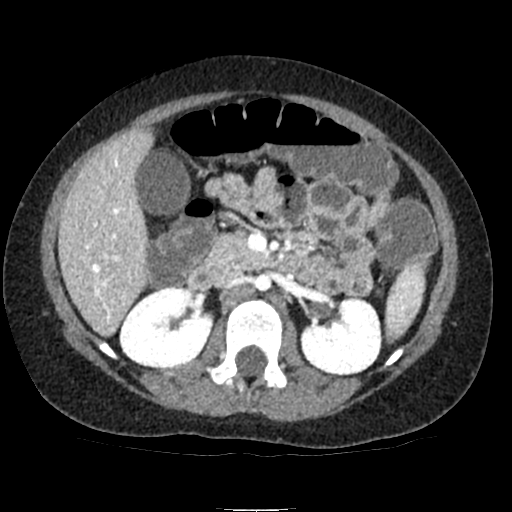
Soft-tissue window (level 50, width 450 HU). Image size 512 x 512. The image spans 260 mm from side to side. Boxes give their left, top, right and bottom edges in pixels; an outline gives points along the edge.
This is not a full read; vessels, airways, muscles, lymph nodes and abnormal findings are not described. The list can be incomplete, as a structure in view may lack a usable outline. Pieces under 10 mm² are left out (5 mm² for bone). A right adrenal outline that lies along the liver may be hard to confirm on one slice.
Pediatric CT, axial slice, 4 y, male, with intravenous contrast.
Outlined structures:
Liver at outline (141, 128) (153, 131) (151, 145) (131, 174) (133, 192) (146, 227) (143, 256) (146, 283) (117, 328) (104, 336) (86, 321) (68, 291) (59, 256) (61, 216) (68, 193) (88, 161) (116, 138). The right kidney is at outline (167, 288) (182, 288) (196, 294) (194, 302) (169, 323) (169, 328) (174, 329) (184, 320) (208, 312) (212, 316) (209, 332) (199, 352) (186, 362) (163, 367) (138, 363) (122, 349) (122, 324) (138, 302). The gallbladder is at outline (153, 151) (167, 152) (175, 156) (183, 164) (189, 176) (189, 195) (184, 204) (173, 213) (152, 213) (140, 204) (136, 196) (133, 184) (134, 171) (141, 159). Large intestine: outline (199, 196) (211, 199) (215, 207) (215, 234) (204, 256) (187, 273) (182, 284) (157, 289) (148, 287) (145, 253) (149, 239) (156, 237) (161, 228) (176, 216) (188, 201); outline (260, 96) (305, 104) (380, 143) (395, 161) (397, 181) (384, 192) (362, 193) (335, 179) (296, 173) (266, 151) (244, 161) (196, 159) (181, 151) (170, 137) (170, 126) (180, 114) (226, 102) (247, 102); outline (403, 198) (413, 198) (428, 208) (435, 225) (438, 243) (427, 271) (421, 261) (415, 261) (392, 277) (385, 273) (380, 263) (375, 246) (375, 230) (383, 212) (391, 204). Duodenum: left=188, top=266, right=217, bottom=288; left=271, top=257, right=309, bottom=281. Small intestine: outline (265, 166) (273, 166) (279, 174) (288, 172) (308, 184) (315, 180) (337, 182) (362, 195) (369, 203) (381, 194) (390, 195) (391, 200) (379, 214) (375, 226) (365, 234) (375, 251) (375, 258) (370, 264) (372, 285) (367, 295) (330, 295) (316, 288) (311, 277) (311, 257) (321, 254) (335, 265) (340, 251) (304, 223) (284, 229) (266, 229) (205, 191) (206, 181) (219, 177) (225, 171) (239, 174) (250, 185) (258, 170). Pancreas: left=206, top=233, right=263, bottom=271. Spinal canal: left=235, top=346, right=267, bottom=374. The left kidney is at outline (349, 298) (363, 300) (374, 310) (380, 327) (379, 350) (373, 361) (360, 371) (345, 374) (324, 371) (306, 357) (301, 346) (302, 334) (309, 326) (329, 328) (333, 322) (338, 322) (340, 304). Spleen at left=386, top=263, right=424, bottom=341. Skeleton: left=100, top=343, right=115, bottom=357; outline (252, 300) (260, 300) (271, 306) (281, 322) (281, 342) (277, 365) (286, 381) (282, 387) (268, 385) (264, 378) (268, 359) (265, 352) (255, 344) (246, 345) (236, 353) (234, 358) (236, 372) (231, 377) (230, 384) (224, 381) (215, 382) (208, 370) (208, 368) (216, 368) (224, 361) (221, 356) (226, 352) (226, 332) (230, 314) (240, 304); left=386, top=349, right=401, bottom=364. The outer skin contour is at outline (229, 54) (273, 56) (310, 63) (380, 92) (405, 108) (433, 134) (469, 185) (484, 223) (491, 256) (493, 290) (489, 334) (481, 364) (468, 389) (448, 411) (427, 426) (399, 437) (332, 449) (304, 449) (191, 435) (128, 437) (97, 431) (74, 421) (56, 409) (34, 382) (1, 300) (1, 251) (30, 180) (63, 135) (112, 93) (158, 70) (198, 58).